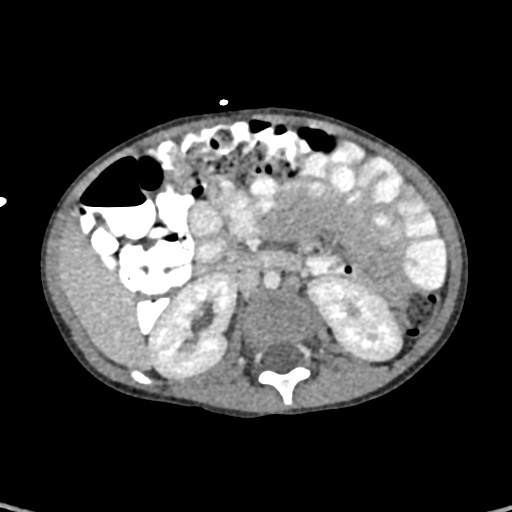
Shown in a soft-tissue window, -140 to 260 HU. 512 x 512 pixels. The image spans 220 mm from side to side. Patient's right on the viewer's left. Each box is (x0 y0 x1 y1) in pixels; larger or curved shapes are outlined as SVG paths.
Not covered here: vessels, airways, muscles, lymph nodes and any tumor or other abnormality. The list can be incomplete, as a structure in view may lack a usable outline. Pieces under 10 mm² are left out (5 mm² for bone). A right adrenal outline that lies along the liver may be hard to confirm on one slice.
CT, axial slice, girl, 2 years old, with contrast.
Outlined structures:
[{"structure": "liver", "location": ["outline M72 219L91 249L111 270L131 299L149 364L146 370L135 369L105 354L89 336L62 288L58 274V251L64 228Z"]},
{"structure": "large intestine", "location": ["outline M239 116L282 118L303 125L322 126L335 131L340 144L331 155L312 152L294 177L276 180L262 174L246 187L223 175L212 177L208 182L207 196L192 202L187 210V224L195 242L191 277L167 301L144 335L138 324L132 295L89 242L72 213L74 200L87 180L115 157L130 154L196 126L226 123Z", "(392 289 442 339)"]},
{"structure": "right kidney", "location": ["outline M218 271L229 273L237 284L233 311L223 333L227 349L210 368L188 377L168 379L149 360L147 346L151 329L183 287L201 276Z"]},
{"structure": "small intestine", "location": ["outline M344 140L389 160L428 204L447 249L445 274L440 287H413L390 305L376 288L355 277L307 274L277 267L282 254L272 241L263 239L245 240L213 261H197L198 241L189 225V211L194 203L208 199L211 180L221 177L240 190H246L261 176L275 182L294 179L302 173L313 154L332 157Z"]},
{"structure": "duodenum", "location": ["outline M261 248H271L274 250L279 255L277 261L268 267L250 266L237 272L214 271L200 275L195 274V269L198 266L209 265L219 261L229 260L237 253L250 252Z"]},
{"structure": "spinal canal", "location": ["(260 343 305 373)"]},
{"structure": "left kidney", "location": ["outline M325 276L344 277L360 282L384 300L402 339L401 348L394 356L383 361H372L352 354L340 344L330 324L307 292L311 280Z"]},
{"structure": "skeleton", "location": ["(132 371 150 383)", "outline M297 367L305 368L309 371V375L299 380L293 387L291 392L290 404H286L284 402L282 395L273 385L262 383L258 379L260 374L265 371H272L277 374H287Z"]},
{"structure": "outer skin contour", "location": ["outline M264 109L298 110L361 128L402 151L431 176L454 210L467 253L466 292L452 332L435 355L399 386L368 401L336 409L238 417L134 397L106 385L71 352L44 296L41 249L56 205L85 173L129 140L154 126L192 114Z"]}]